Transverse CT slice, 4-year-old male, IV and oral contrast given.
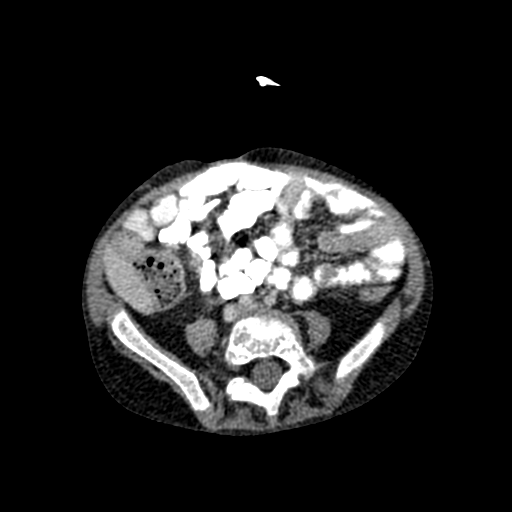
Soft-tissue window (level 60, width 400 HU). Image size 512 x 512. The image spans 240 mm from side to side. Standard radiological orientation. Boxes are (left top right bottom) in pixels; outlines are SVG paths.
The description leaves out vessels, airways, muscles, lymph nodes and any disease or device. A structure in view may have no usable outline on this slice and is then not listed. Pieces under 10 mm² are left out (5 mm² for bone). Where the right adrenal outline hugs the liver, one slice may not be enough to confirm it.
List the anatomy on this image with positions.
[{"structure": "liver", "location": ["outline M106 247H109L133 270L143 283L153 305L151 313L146 314L137 311L113 289L106 277L103 266V253Z"]},
{"structure": "small intestine", "location": ["outline M232 162L262 164L325 178L375 202L391 218L403 241L406 262L400 276L391 283L322 289L311 300L297 306L292 304L285 291L269 285L258 286L252 294H238L224 300L214 287L205 294L200 291L198 274L190 266V251L183 245L172 248L152 240L125 258L114 249L110 240L112 233L129 212L180 188L211 166Z with a hole M231 185L236 187V191L216 217L227 244L235 232L252 227L267 209H274L279 219L268 234L256 238L250 246L238 248L227 260L218 263L212 256L209 231L204 229L192 234L191 223L202 221L222 200L218 196L206 202V195L220 193Z with a hole M324 202L332 210L336 224L319 233L317 249L327 254L353 251H365L366 254L346 263L320 262L314 266L311 276L297 274L293 270L300 263L301 255L294 241L296 222L315 220Z"]},
{"structure": "large intestine", "location": ["(126 246 186 311)", "(358 284 395 304)"]},
{"structure": "skeleton", "location": ["outline M121 311L125 313L137 331L149 344L195 376L209 404L206 408L195 409L181 387L169 375L154 363L128 347L115 334L112 328V322L115 316Z", "outline M250 317H257L267 322L276 320L288 327L303 355L313 365L312 369L297 375L298 382L284 391L276 412L271 415L264 406L232 399L226 392L231 380L242 378L262 393L269 394L291 368L285 359L272 353L254 357L240 364L233 363L226 357L235 325L242 319Z", "outline M378 323H380L383 328V333L379 343L359 365L352 368L343 376L337 377L338 368L344 357L364 339Z"]},
{"structure": "outer skin contour", "location": ["outline M259 148L288 149L337 166L379 190L406 216L425 248L432 272V304L421 344L404 372L375 397L343 414L303 427L234 436L177 427L134 413L106 389L90 354L82 312V281L92 244L118 204L160 169L176 162L228 158Z"]}]